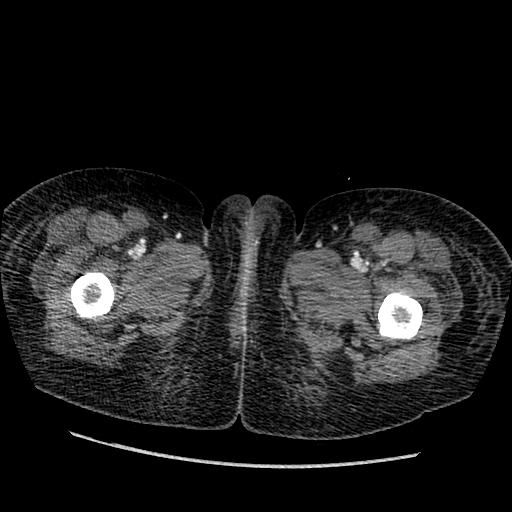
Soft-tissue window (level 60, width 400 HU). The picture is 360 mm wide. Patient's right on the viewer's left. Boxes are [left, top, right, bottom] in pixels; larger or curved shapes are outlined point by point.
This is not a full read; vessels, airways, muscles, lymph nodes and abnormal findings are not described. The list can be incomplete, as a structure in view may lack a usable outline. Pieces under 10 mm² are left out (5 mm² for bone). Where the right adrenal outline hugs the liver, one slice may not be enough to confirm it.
Pediatric CT, axial slice, female aged 12, contrast-enhanced.
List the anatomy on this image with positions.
[{"structure": "right proximal femur", "location": ["[71, 271, 114, 318]"], "area": "7.8 cm²"},
{"structure": "left proximal femur", "location": ["[378, 294, 422, 338]"], "area": "8.2 cm²"},
{"structure": "skin surface", "location": ["outline 107,166 141,170 169,178 190,190 208,210 233,195 250,198 271,195 302,214 328,196 360,188 418,190 457,204 479,219 511,257 510,296 495,344 475,386 462,400 406,425 363,437 332,441 263,435 240,425 221,430 195,430 135,423 95,413 45,393 34,382 22,359 1,296 1,217 11,202 45,180 73,170"]}]